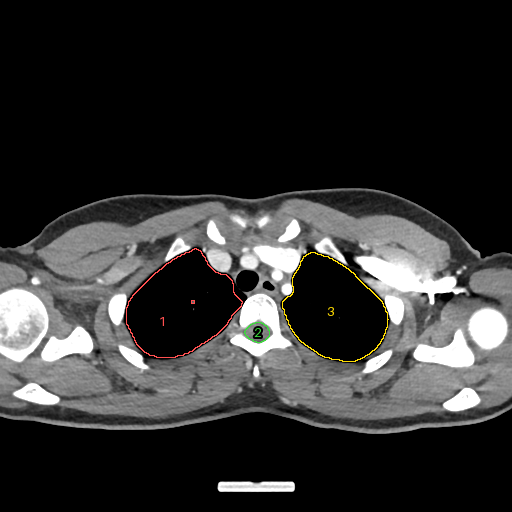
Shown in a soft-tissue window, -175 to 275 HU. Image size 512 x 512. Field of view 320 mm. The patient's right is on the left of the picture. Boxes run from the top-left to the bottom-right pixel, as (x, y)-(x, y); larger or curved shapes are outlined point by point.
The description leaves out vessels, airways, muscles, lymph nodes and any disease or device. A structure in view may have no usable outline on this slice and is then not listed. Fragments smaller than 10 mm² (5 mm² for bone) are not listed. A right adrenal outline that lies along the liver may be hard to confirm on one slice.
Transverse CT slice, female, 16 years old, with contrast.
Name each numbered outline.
1: right lung
2: spinal canal
3: left lung
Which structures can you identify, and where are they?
- Spinal canal: (244, 322)-(269, 342)
- Right lung: outline (194, 248) (201, 251) (216, 272) (226, 274) (232, 280) (233, 291) (242, 301) (241, 306) (216, 335) (192, 351) (175, 357) (149, 355) (136, 344) (126, 324) (128, 301) (166, 263)
- Left lung: outline (310, 252) (328, 256) (348, 268) (385, 307) (388, 319) (383, 338) (374, 350) (360, 359) (342, 361) (324, 357) (301, 342) (288, 324) (282, 301) (292, 293) (292, 277) (303, 256)
- Esophagus: (253, 276)-(278, 296)
- Bones: outline (12, 289) (25, 290) (36, 296) (43, 304) (48, 318) (45, 334) (34, 349) (21, 361) (15, 361) (1, 353) (1, 294); outline (29, 383) (35, 383) (47, 392) (57, 396) (59, 399) (58, 401) (52, 404) (42, 404) (23, 399) (14, 394) (14, 392) (21, 389); outline (78, 326) (83, 328) (91, 338) (92, 348) (88, 353) (69, 353) (53, 361) (46, 361) (42, 359) (41, 352) (52, 336) (54, 336) (57, 339) (64, 339); (108, 294)-(126, 324); outline (121, 345) (137, 352) (141, 356) (142, 362) (147, 367) (142, 369) (127, 360) (119, 349); (166, 238)-(189, 259); (207, 220)-(225, 244); outline (255, 294) (265, 294) (274, 301) (277, 308) (280, 334) (290, 343) (290, 345) (284, 348) (271, 348) (260, 356) (256, 356) (243, 347) (233, 344) (230, 341) (236, 334) (241, 334) (253, 342) (260, 343) (273, 333) (271, 328) (259, 319) (245, 327) (240, 325) (239, 320) (242, 307) (246, 300); (233, 217)-(245, 226); (258, 217)-(268, 226); outline (293, 219) (297, 222) (299, 226) (298, 233) (291, 239) (283, 242) (278, 241) (279, 237) (285, 232) (287, 226); outline (324, 238) (329, 239) (339, 251) (343, 257) (344, 262) (340, 261) (335, 257) (332, 257) (327, 253) (323, 253) (316, 249) (316, 244); outline (388, 350) (391, 351) (391, 354) (382, 365) (370, 372) (364, 371) (366, 364) (370, 359); (385, 295)-(404, 324); outline (458, 329) (462, 331) (466, 345) (470, 349) (474, 357) (473, 363) (470, 366) (453, 367) (435, 362) (420, 361) (414, 357) (414, 351) (419, 344) (425, 344) (432, 347) (444, 347) (450, 344) (454, 338) (455, 332); (443, 387)-(479, 410); (468, 308)-(507, 349)
- Skin surface: outline (327, 188) (367, 188) (395, 194) (444, 220) (478, 251) (485, 254) (510, 253) (510, 411) (478, 423) (395, 433) (330, 429) (268, 413) (245, 413) (163, 429) (89, 429) (1, 417) (1, 246) (22, 244) (63, 214) (115, 196) (218, 194) (255, 198)